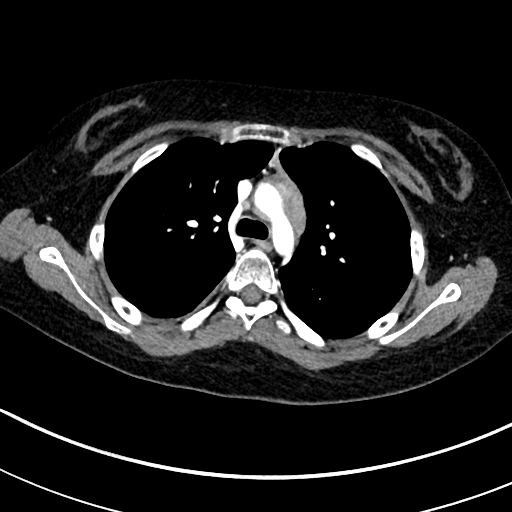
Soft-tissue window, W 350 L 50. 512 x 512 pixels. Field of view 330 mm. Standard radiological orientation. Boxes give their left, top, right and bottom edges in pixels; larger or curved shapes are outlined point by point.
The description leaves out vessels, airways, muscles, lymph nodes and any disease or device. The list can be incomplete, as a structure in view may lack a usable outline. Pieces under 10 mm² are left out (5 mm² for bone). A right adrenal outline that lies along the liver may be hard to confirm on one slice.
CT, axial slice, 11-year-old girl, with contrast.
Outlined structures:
| Label | Position |
|---|---|
| Spinal canal | outline (250, 285) (258, 287) (261, 291) (260, 299) (254, 303) (248, 303) (244, 301) (241, 295) (242, 290) |
| Right lung | outline (190, 138) (205, 138) (220, 146) (250, 140) (263, 142) (273, 152) (254, 175) (239, 179) (235, 185) (236, 202) (225, 223) (235, 253) (230, 267) (191, 310) (181, 315) (158, 317) (127, 299) (111, 279) (104, 254) (106, 218) (122, 189) (139, 171) (174, 144) with a hole (216, 213) (222, 221) (214, 233) (211, 230) (215, 223) (211, 217) with a hole (187, 219) (196, 219) (199, 226) (189, 228) (185, 224) |
| Left lung | outline (317, 142) (345, 146) (381, 173) (395, 192) (409, 225) (411, 276) (405, 290) (386, 313) (363, 331) (349, 337) (326, 337) (305, 323) (288, 304) (278, 274) (292, 258) (307, 221) (304, 197) (284, 169) (280, 153) (285, 148) (305, 148) |
| Esophagus | left=253, top=241, right=273, bottom=252 |
| Right breast | outline (143, 84) (181, 88) (196, 95) (203, 107) (193, 117) (165, 119) (131, 133) (78, 171) (64, 169) (56, 159) (56, 146) (70, 117) (97, 97) |
| Left breast | outline (406, 113) (436, 116) (480, 149) (493, 177) (492, 202) (484, 215) (462, 218) (453, 214) (411, 158) (378, 134) (378, 126) (385, 118) |
| Bones | outline (46, 247) (54, 247) (60, 253) (64, 263) (67, 266) (75, 282) (95, 305) (108, 317) (118, 324) (127, 328) (129, 331) (125, 332) (120, 328) (117, 328) (117, 331) (115, 329) (110, 329) (106, 325) (102, 314) (79, 293) (66, 271) (57, 264) (43, 260) (39, 256) (40, 250); outline (100, 225) (103, 225) (103, 241) (101, 250) (98, 256) (96, 257) (90, 249) (89, 240) (93, 228) (95, 226); outline (114, 297) (119, 297) (125, 300) (138, 310) (140, 314) (140, 319) (138, 323) (132, 324) (124, 319) (118, 313) (112, 302) (112, 299); outline (162, 144) (164, 144) (166, 147) (161, 153) (139, 167) (135, 171) (133, 170) (135, 163) (144, 153); outline (213, 304) (215, 304) (214, 307) (195, 327) (191, 329) (183, 329) (182, 325) (187, 319); outline (231, 296) (239, 299) (246, 307) (257, 307) (262, 302) (270, 300) (276, 305) (276, 308) (273, 311) (262, 315) (256, 319) (249, 329) (247, 329) (245, 326) (245, 322) (241, 316) (239, 314) (233, 316) (230, 313) (231, 310) (226, 305) (226, 301); outline (251, 250) (259, 250) (269, 261) (273, 271) (273, 277) (278, 282) (276, 291) (273, 293) (265, 291) (254, 281) (247, 283) (238, 290) (234, 290) (229, 287) (227, 279) (228, 274) (234, 269) (237, 261) (245, 253); outline (240, 124) (268, 124) (271, 126) (282, 126) (286, 128) (289, 132) (289, 142) (287, 144) (284, 144) (258, 138) (245, 138) (234, 141) (231, 138) (231, 131); left=278, top=321, right=289, bottom=332; outline (283, 303) (290, 312) (321, 338) (323, 342) (322, 345) (316, 345) (302, 338) (298, 334) (296, 328) (284, 311); outline (355, 145) (362, 146) (370, 151) (377, 158) (381, 167) (377, 166) (367, 158) (356, 153) (352, 149) (352, 147); outline (450, 283) (455, 283) (460, 288) (460, 295) (456, 300) (440, 303) (433, 307) (411, 327) (387, 343) (382, 343) (379, 337) (372, 338) (369, 336) (368, 331) (370, 327) (377, 320) (389, 313) (396, 313) (397, 318) (394, 324) (380, 337) (381, 338) (387, 336) (404, 328) (435, 301) (446, 286); outline (413, 231) (420, 235) (424, 251) (423, 263) (417, 273) (414, 271) (412, 260) (411, 235) |
| Skin surface | outline (164, 78) (208, 78) (286, 88) (376, 94) (425, 108) (461, 128) (487, 153) (510, 189) (510, 336) (452, 373) (409, 391) (346, 403) (286, 405) (223, 397) (140, 379) (91, 359) (2, 311) (1, 172) (25, 156) (63, 116) (82, 102) (114, 88) |